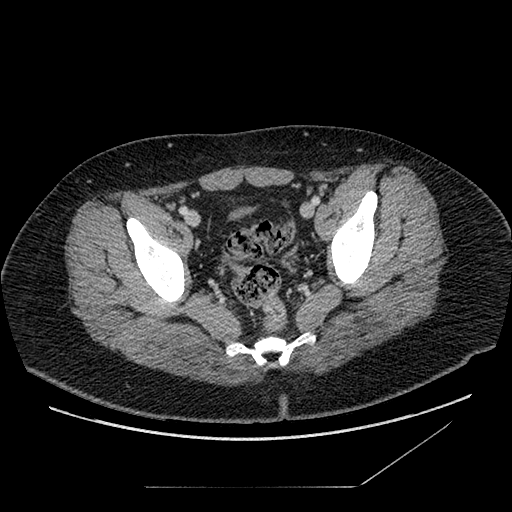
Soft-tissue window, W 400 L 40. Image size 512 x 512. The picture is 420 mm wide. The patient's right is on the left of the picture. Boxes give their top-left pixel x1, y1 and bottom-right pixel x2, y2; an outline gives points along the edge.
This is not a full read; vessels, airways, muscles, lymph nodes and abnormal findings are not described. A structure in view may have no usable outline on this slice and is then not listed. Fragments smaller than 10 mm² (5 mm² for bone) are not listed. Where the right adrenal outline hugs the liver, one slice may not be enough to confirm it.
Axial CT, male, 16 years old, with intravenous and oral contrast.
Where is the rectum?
Outline [256, 261, 272, 264, 279, 270, 281, 275, 282, 284, 278, 294, 287, 311, 287, 322, 282, 329, 277, 331, 271, 330, 266, 325, 264, 316, 260, 311, 242, 303, 231, 288, 232, 280, 236, 273, 245, 265]; 16.9 cm².
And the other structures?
Large intestine: outline [287, 208, 296, 221, 297, 236, 294, 242, 269, 263, 248, 265, 232, 272, 223, 253, 228, 237, 237, 230, 252, 226, 262, 219, 276, 215]; 19.4 cm²
Bones: outline [131, 218, 137, 220, 154, 240, 176, 253, 181, 259, 183, 265, 183, 292, 176, 300, 172, 302, 164, 300, 147, 282, 141, 272, 136, 260, 134, 244, 126, 226]; outline [304, 334, 309, 334, 314, 339, 308, 345, 304, 342, 297, 345, 291, 351, 289, 358, 285, 364, 282, 364, 280, 362, 281, 352, 278, 350, 267, 349, 263, 351, 261, 355, 264, 361, 262, 363, 258, 363, 249, 353, 238, 352, 230, 354, 228, 352, 228, 348, 233, 342, 238, 343, 249, 350, 252, 350, 257, 342, 266, 338, 278, 338, 287, 344, 290, 344, 296, 341]; outline [368, 192, 374, 193, 377, 198, 373, 214, 371, 255, 367, 266, 360, 276, 352, 283, 346, 283, 336, 273, 332, 261, 332, 241, 336, 232, 356, 212, 363, 197]
Skin surface: outline [296, 124, 356, 128, 388, 136, 455, 169, 495, 203, 510, 225, 511, 272, 509, 296, 499, 332, 488, 350, 458, 370, 385, 403, 326, 419, 272, 425, 192, 425, 141, 417, 79, 397, 28, 369, 16, 344, 2, 295, 1, 265, 23, 224, 63, 177, 100, 152, 142, 138, 169, 134, 226, 134]